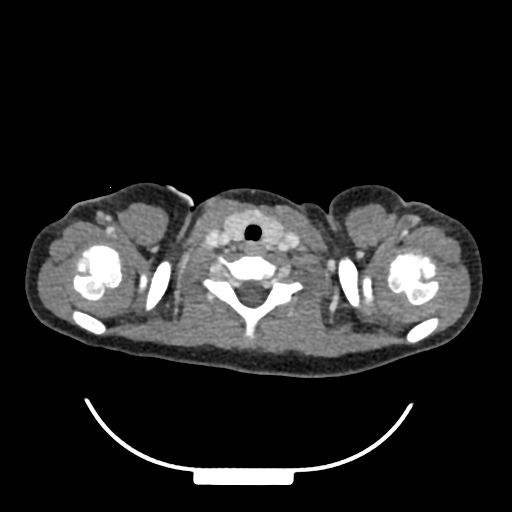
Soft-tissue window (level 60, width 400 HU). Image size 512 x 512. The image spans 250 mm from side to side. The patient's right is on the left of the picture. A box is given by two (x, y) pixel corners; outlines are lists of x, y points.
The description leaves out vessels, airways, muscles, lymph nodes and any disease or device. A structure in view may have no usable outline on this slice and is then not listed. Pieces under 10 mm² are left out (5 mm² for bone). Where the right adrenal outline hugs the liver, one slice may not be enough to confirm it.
Pediatric CT, axial slice, 3-year-old male, with contrast.
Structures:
The vertebral canal is at (235, 280)-(269, 307). Esophagus: (244, 242)-(265, 254). The bone is at (74, 246)-(121, 299); (74, 312)-(103, 333); outline (164, 262) (169, 266) (169, 278) (167, 286) (157, 302) (152, 307) (148, 307) (146, 305) (146, 302) (152, 278) (158, 267); outline (207, 280) (228, 283) (238, 301) (242, 305) (252, 309) (259, 307) (265, 302) (272, 290) (274, 282) (283, 284) (297, 283) (300, 287) (286, 302) (274, 306) (265, 313) (255, 323) (251, 333) (249, 334) (246, 330) (246, 321) (244, 318) (227, 302) (209, 290) (205, 284); (225, 256)-(274, 279); (339, 260)-(359, 305); (363, 279)-(371, 299); (388, 254)-(437, 303); (408, 319)-(437, 341). The body surface (skin) is at outline (147, 182) (172, 187) (196, 204) (225, 190) (255, 188) (292, 200) (313, 202) (324, 210) (336, 195) (349, 188) (366, 184) (387, 188) (440, 210) (467, 228) (481, 259) (479, 301) (467, 324) (446, 343) (374, 369) (338, 377) (258, 375) (142, 357) (88, 345) (45, 325) (32, 310) (26, 295) (26, 264) (36, 237) (80, 202).